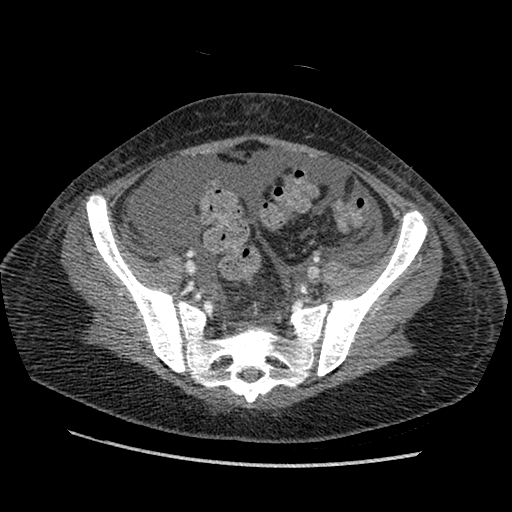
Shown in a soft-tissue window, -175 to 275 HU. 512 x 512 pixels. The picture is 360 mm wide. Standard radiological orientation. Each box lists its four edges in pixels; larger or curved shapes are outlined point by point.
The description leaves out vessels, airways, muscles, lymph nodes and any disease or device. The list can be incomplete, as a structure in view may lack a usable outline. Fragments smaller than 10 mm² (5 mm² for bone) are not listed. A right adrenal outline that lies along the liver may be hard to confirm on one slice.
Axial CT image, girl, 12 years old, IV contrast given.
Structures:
| Label | Position |
|---|---|
| Large intestine | outline (211, 181) (234, 191) (241, 200) (251, 230) (249, 241) (260, 254) (257, 272) (249, 281) (231, 283) (224, 280) (219, 275) (222, 258) (210, 255) (204, 247) (203, 234) (206, 225) (198, 216) (198, 207) (202, 192); left=257, top=167, right=319, bottom=231; left=330, top=180, right=381, bottom=234 |
| Bones | outline (92, 196) (99, 196) (105, 201) (114, 242) (121, 258) (135, 278) (147, 288) (171, 296) (175, 316) (179, 322) (181, 354) (185, 367) (182, 372) (175, 371) (156, 355) (136, 302) (98, 251) (86, 206); outline (180, 302) (204, 314) (202, 332) (206, 341) (225, 340) (252, 330) (262, 330) (294, 344) (299, 341) (299, 336) (291, 321) (293, 314) (323, 304) (327, 309) (320, 335) (311, 344) (313, 359) (304, 370) (307, 375) (293, 386) (276, 384) (249, 402) (243, 394) (226, 385) (208, 387) (192, 376) (195, 375) (186, 356) (188, 340) (181, 323) with a hole (223, 355) (229, 355) (232, 363) (214, 372) (210, 365) with a hole (265, 355) (283, 359) (289, 366) (284, 370) (266, 366) (262, 362) with a hole (240, 369) (256, 369) (261, 378) (255, 383) (240, 383) (235, 377); outline (414, 211) (422, 216) (427, 228) (414, 258) (370, 306) (354, 334) (345, 358) (330, 371) (322, 376) (318, 375) (321, 345) (333, 302) (359, 297) (377, 280) (396, 248) (404, 216) |
| Skin surface | outline (244, 92) (302, 98) (349, 120) (421, 176) (458, 214) (486, 250) (499, 272) (507, 302) (487, 363) (474, 387) (462, 399) (416, 419) (348, 437) (273, 445) (198, 439) (149, 429) (65, 397) (32, 377) (18, 349) (1, 296) (1, 258) (38, 222) (75, 178) (119, 145) (186, 104) (212, 96) |